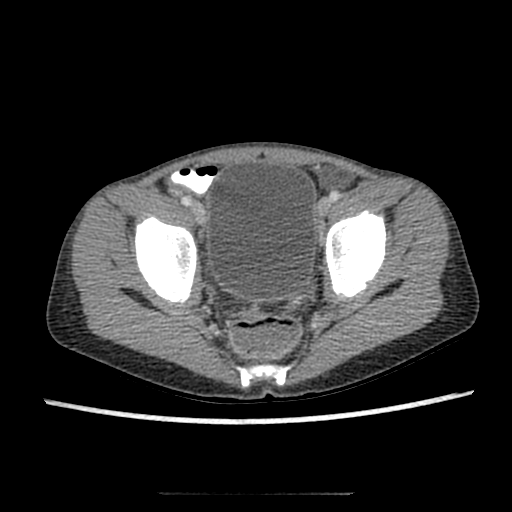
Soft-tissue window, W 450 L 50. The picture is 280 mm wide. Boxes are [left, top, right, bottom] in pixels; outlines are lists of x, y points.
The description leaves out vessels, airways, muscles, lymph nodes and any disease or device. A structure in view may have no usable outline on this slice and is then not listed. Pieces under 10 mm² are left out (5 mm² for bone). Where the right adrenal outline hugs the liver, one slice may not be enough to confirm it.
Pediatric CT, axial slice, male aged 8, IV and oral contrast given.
Structures:
Large intestine: [171, 165, 220, 194]; [315, 163, 357, 190]
Urinary bladder: outline 250,162 293,165 305,173 314,189 315,233 311,275 301,288 278,299 258,301 232,295 216,282 209,266 206,229 209,186 215,176 228,166
Rectum: outline 260,314 289,315 299,321 299,337 284,355 276,358 247,358 238,355 233,349 228,331 230,318 235,315
Bones: outline 152,216 166,224 184,228 193,239 196,265 189,296 183,301 172,302 156,293 138,267 135,248 136,228; outline 257,366 272,366 275,371 269,375 263,372 259,376 252,373 249,383 246,386 243,386 241,383 240,371 238,368 243,368 249,373 253,368; [274, 366, 289, 384]; outline 364,210 383,220 386,238 384,259 373,278 365,283 364,289 355,295 346,296 341,292 336,293 332,288 326,260 326,238 334,224 358,215
Skin surface: outline 259,141 327,150 411,176 431,188 446,204 456,222 475,281 478,310 470,327 409,361 347,387 292,399 256,401 215,399 174,391 80,355 55,340 48,328 47,304 58,255 73,219 92,195 116,180 198,150